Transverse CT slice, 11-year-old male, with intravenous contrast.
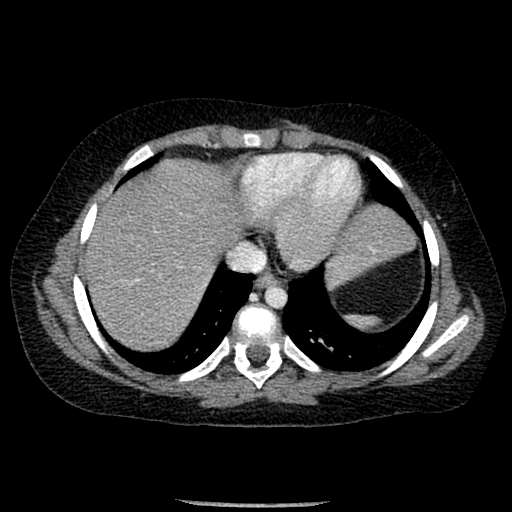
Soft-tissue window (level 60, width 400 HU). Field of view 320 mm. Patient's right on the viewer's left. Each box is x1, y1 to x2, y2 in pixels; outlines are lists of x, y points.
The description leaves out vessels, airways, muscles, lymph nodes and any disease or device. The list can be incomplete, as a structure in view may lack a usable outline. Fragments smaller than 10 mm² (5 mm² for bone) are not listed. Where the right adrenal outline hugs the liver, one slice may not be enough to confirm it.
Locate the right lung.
Outline [228, 270, 237, 274, 249, 274, 251, 288, 247, 298, 233, 314, 229, 328, 221, 340, 196, 365, 181, 370, 172, 368, 156, 371, 131, 361, 121, 353, 119, 348, 137, 354, 155, 354, 176, 346, 187, 335, 215, 274].
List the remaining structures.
- Liver: outline [175, 159, 196, 160, 225, 172, 235, 199, 239, 230, 223, 252, 181, 335, 162, 349, 138, 351, 115, 340, 100, 321, 88, 286, 87, 249, 98, 218, 113, 195, 148, 168]; outline [369, 202, 381, 204, 395, 211, 412, 230, 416, 240, 414, 246, 337, 287, 326, 285, 326, 264, 336, 242, 354, 213]
- Heart: outline [278, 152, 345, 154, 354, 160, 362, 182, 360, 195, 325, 257, 301, 272, 289, 269, 282, 262, 262, 231, 245, 214, 239, 196, 239, 177, 245, 165, 256, 156]
- Vertebral canal: x1=247 y1=346 x2=267 y2=361
- Esophagus: x1=255 y1=273 x2=273 y2=288
- Left lung: outline [316, 273, 321, 275, 329, 307, 342, 322, 361, 334, 372, 336, 395, 328, 426, 293, 427, 304, 410, 337, 390, 357, 363, 369, 327, 367, 303, 351, 284, 327, 284, 309, 290, 297, 290, 284, 303, 282, 309, 286, 310, 277, 313, 279] with a hole [322, 331, 327, 334, 325, 341, 334, 347, 335, 356, 320, 344, 309, 342, 309, 337, 315, 338]; outline [369, 162, 397, 189, 403, 197, 417, 223, 417, 227, 415, 227, 397, 209, 387, 203, 382, 202, 374, 194, 372, 190, 370, 174, 368, 172, 367, 164]
- Spleen: x1=342 y1=313 x2=378 y2=329
- Bone: outline [75, 278, 77, 278, 83, 286, 98, 335, 104, 345, 103, 348, 92, 337, 79, 313, 73, 290]; outline [94, 205, 96, 207, 96, 216, 92, 229, 87, 238, 82, 240, 81, 229, 84, 219, 92, 206]; outline [145, 146, 149, 148, 151, 155, 126, 169, 124, 167, 128, 160, 137, 151]; outline [225, 339, 227, 339, 228, 343, 228, 352, 219, 360, 210, 371, 194, 379, 186, 381, 182, 379, 184, 374, 202, 363]; outline [273, 343, 279, 345, 278, 353, 281, 362, 277, 368, 263, 381, 261, 386, 258, 387, 251, 379, 237, 368, 234, 361, 236, 358, 235, 346, 237, 344, 245, 345, 245, 356, 249, 362, 247, 369, 252, 373, 256, 373, 266, 370, 268, 368, 266, 363, 270, 357, 269, 345]; x1=239 y1=307 x2=274 y2=336; x1=244 y1=134 x2=260 y2=146; outline [286, 337, 317, 367, 316, 370, 309, 370, 303, 367, 286, 353, 284, 349]; outline [370, 153, 376, 155, 394, 172, 398, 177, 401, 185, 397, 185, 392, 182, 382, 172, 369, 157, 368, 154]; outline [433, 304, 435, 304, 436, 306, 435, 316, 431, 327, 423, 341, 418, 348, 401, 365, 385, 373, 385, 371, 398, 358, 406, 347, 428, 309]; outline [424, 222, 427, 222, 431, 227, 437, 243, 439, 253, 437, 263, 434, 263, 431, 260, 428, 252, 428, 247, 424, 234]; outline [463, 316, 467, 317, 465, 325, 454, 336, 443, 343, 429, 355, 424, 355, 424, 351, 433, 344, 455, 321]
- Body surface (skin): outline [176, 98, 222, 98, 276, 106, 329, 102, 363, 104, 402, 118, 433, 142, 461, 183, 491, 253, 504, 301, 501, 326, 489, 359, 472, 391, 460, 405, 437, 413, 405, 413, 326, 427, 176, 425, 85, 411, 58, 397, 41, 381, 22, 347, 10, 294, 10, 268, 18, 240, 68, 156, 91, 131, 126, 110]